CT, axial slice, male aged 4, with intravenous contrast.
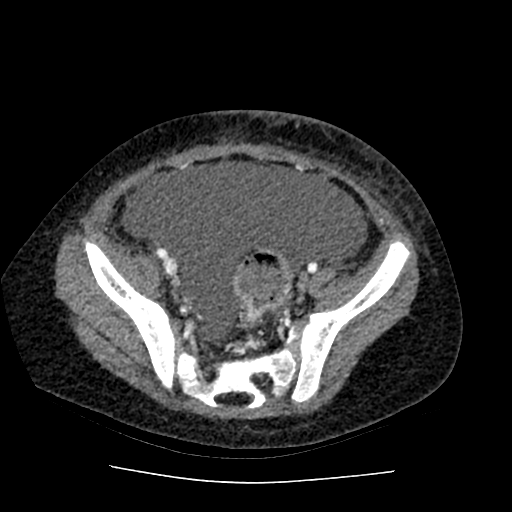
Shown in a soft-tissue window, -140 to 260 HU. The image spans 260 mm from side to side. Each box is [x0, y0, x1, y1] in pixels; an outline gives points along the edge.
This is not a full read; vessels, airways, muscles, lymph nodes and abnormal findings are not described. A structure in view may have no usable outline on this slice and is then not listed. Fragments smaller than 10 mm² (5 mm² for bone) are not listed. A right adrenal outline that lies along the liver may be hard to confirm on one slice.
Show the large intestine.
Outline 261,246 273,247 285,257 289,272 288,293 281,305 264,315 255,326 249,327 242,321 240,298 233,287 233,275 238,263.
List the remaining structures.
- Bones: outline 87,242 95,244 125,281 140,295 159,305 167,316 174,338 174,367 170,387 166,386 156,373 146,344 134,321 97,283 85,249; outline 286,349 295,362 295,370 286,384 287,387 277,395 274,393 275,381 268,371 253,372 248,379 265,399 259,406 252,408 249,405 255,396 245,390 233,389 217,393 213,397 216,404 211,406 185,391 184,381 177,372 178,358 185,353 195,360 194,378 197,381 210,384 219,377 219,369 225,363 251,361 278,354; [288, 327, 294, 341]; outline 395,242 402,243 409,253 393,283 381,297 339,329 324,360 316,390 302,401 295,400 292,395 300,372 300,344 304,328 310,322 310,316 314,313 336,310 354,298 373,277 387,255 390,245
- Skin surface: outline 225,109 283,111 333,124 379,151 417,191 443,242 461,306 461,341 457,357 445,380 426,398 378,423 319,443 285,449 231,450 187,443 135,429 55,397 35,382 22,358 1,300 1,272 58,200 114,148 166,120